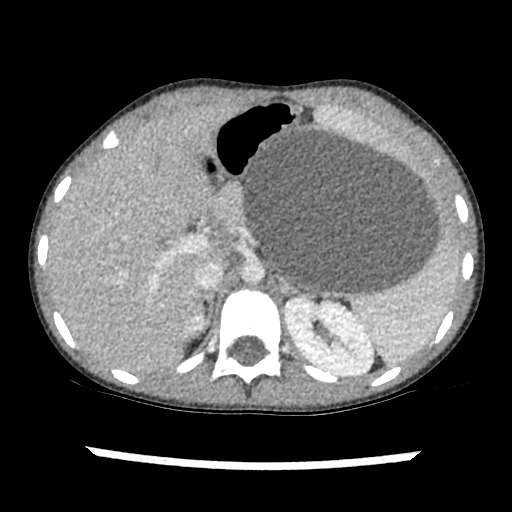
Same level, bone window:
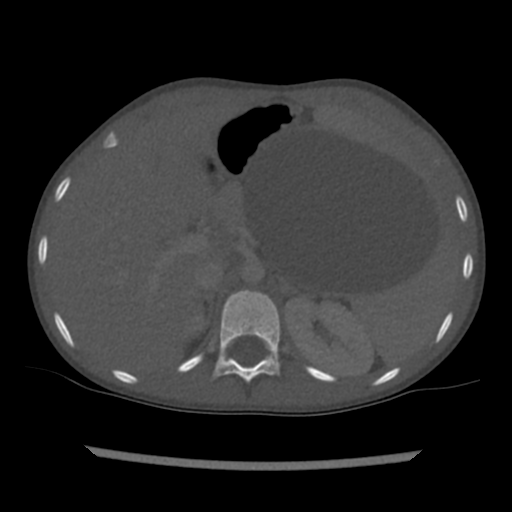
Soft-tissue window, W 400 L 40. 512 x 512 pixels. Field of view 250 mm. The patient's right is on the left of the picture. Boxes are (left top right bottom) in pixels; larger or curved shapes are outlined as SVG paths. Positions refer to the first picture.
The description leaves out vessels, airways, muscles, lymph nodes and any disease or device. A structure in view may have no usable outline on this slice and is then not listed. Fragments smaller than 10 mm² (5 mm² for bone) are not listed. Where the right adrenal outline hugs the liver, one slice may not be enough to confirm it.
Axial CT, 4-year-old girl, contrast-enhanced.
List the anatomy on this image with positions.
- Liver: outline M218 103L243 106L225 115L213 127L210 150L199 161V170L209 191L206 211L190 220L187 229L192 233H203L218 243L226 251V263L223 267L213 262L206 263L195 270L199 303L203 308L191 314L181 328L183 356L177 364L150 373H135L104 365L78 344L58 309L52 291L49 241L62 203L83 170L147 121L175 110Z
- Right kidney: (183 313 205 343)
- Right adrenal gland: (201 290 215 328)
- Stomach: outline M275 97L286 98L295 103L301 112L300 121L295 126L275 134L257 151L243 179L229 177L212 191L202 171V160L214 151L213 140L218 125L250 105Z
- Pancreas: (209 179 243 224)
- Spinal canal: (230 336 266 364)
- Spleen: outline M330 103L363 114L405 140L439 178L455 215L459 271L451 300L431 337L415 352L391 365L380 357L350 302L304 289L289 280L264 254L244 217L247 177L258 153L276 136L294 128L313 125V109Z
- Left adrenal gland: outline M273 273L280 274L288 283L298 290L304 293L314 295L316 297L311 298L296 294H291L287 296L281 295L277 281L272 274Z
- Left kidney: outline M294 296L318 304L330 299L342 304L352 313L367 334L374 351L371 366L365 373L347 377L332 375L316 366L297 349L288 333L284 317V305Z
- Bones: (37 235 48 265); (53 312 75 347); (54 176 71 202); (103 131 118 148); (112 369 138 384); (177 353 202 372); (210 341 214 350); outline M245 289L266 294L277 309L280 326L277 352L279 374L260 373L248 382L235 373L213 378L220 352L219 330L223 306L231 294Z with a hole M246 334L256 335L262 339L270 351L269 355L250 367L240 365L233 358L227 359L225 355L228 345L238 336Z; (305 366 336 382); (372 367 400 385); (432 158 441 167); (435 311 453 342); (455 195 468 222); (462 253 473 279)
- Skin surface: outline M192 78L274 86L333 79L365 82L403 101L444 140L467 176L477 201L483 228L484 274L479 302L467 329L451 351L423 377L379 401L334 413L294 416L200 413L157 407L122 397L82 375L57 350L36 311L28 274L30 236L42 196L70 154L115 113L155 88Z